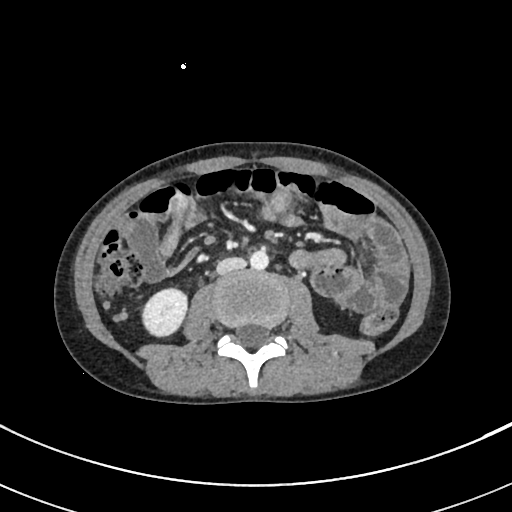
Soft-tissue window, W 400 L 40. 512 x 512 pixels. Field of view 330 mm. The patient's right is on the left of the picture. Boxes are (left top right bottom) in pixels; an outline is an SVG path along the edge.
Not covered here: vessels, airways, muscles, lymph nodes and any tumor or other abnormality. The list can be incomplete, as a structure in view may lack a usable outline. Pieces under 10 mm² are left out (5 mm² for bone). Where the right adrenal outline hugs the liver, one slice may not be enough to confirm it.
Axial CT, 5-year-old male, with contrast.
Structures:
[{"structure": "large intestine", "location": ["outline M112 227L117 228L119 231L122 247L125 250L134 251L140 256L144 265V274L141 283L137 287L124 285L121 294L111 298L109 300V308L105 309L103 307L105 300L96 292L94 279L100 270V266L96 261L98 249L104 236Z", "(112 312 127 322)", "outline M383 308H395L399 312L397 319L389 328L377 335H369L359 330L358 327L363 317Z"]},
{"structure": "small intestine", "location": ["outline M233 167H264L302 172L321 180H336L372 200L376 213L398 233L409 261L408 287L401 303L359 312L319 293L312 286L310 271L292 266L288 258L290 253L296 249L315 252L339 248L345 252L349 266L355 267L364 277H370L375 273L371 240L361 235L355 243L317 225L324 219L314 201H303L295 209V213L307 223L304 226L268 221L260 213V202L246 192L203 197L200 207L207 218L182 232L165 262L166 268L179 264L193 247L202 248L176 274L154 283L147 282L144 258L129 245L113 223L135 208L146 195L166 184L185 182L193 185L202 174Z"]},
{"structure": "right kidney", "location": ["outline M168 288L180 290L185 294L187 299V309L183 320L175 331L168 335L157 336L150 333L144 326L142 321V310L146 302L155 293Z"]},
{"structure": "skeleton", "location": ["outline M226 335L229 337V340L231 342L241 346L249 354H254L264 345L276 343L277 342L275 339L279 336L285 340L287 347L284 349L285 353L283 355L268 358L261 364L257 373V385L255 387H251L244 365L239 360L233 357L223 356L218 353V342Z"]},
{"structure": "outer skin contour", "location": ["outline M220 142H293L337 152L380 176L421 214L445 258L450 302L445 329L438 344L415 370L384 387L334 399L199 405L156 401L122 393L98 381L77 363L60 335L54 310L56 270L72 230L103 195L134 172L172 154Z"]}]